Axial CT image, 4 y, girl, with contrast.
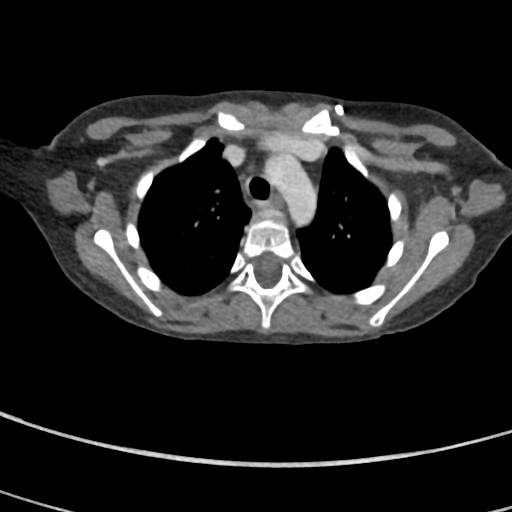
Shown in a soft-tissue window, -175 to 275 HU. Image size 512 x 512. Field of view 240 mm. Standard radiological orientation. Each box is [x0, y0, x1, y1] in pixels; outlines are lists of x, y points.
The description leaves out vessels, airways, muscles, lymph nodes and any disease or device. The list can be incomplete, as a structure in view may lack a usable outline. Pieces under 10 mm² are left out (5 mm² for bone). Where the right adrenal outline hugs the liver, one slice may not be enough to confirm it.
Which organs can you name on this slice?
Spinal canal, right lung, left lung and esophagus.
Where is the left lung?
Outline 334,148 385,201 391,238 385,258 369,284 343,293 332,291 316,280 302,260 299,239 299,232 309,228 316,218 324,163.
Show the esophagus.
At [272, 192, 284, 210].
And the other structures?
- Spinal canal: [254, 252, 280, 287]
- Right lung: outline 212,139 221,145 219,159 232,170 249,218 241,229 235,257 227,274 206,291 192,295 172,288 156,272 140,239 138,221 154,179 165,170 185,162
- Bones: outline 99,230 105,230 110,235 113,244 113,249 117,258 147,299 160,311 159,315 156,315 150,309 149,306 132,287 114,259 94,241 94,236; [126, 224, 138, 247]; [137, 173, 152, 197]; [138, 267, 159, 290]; [179, 140, 204, 160]; [218, 112, 243, 130]; [232, 254, 244, 271]; outline 248,264 252,266 256,282 264,289 271,289 280,281 282,277 282,269 285,264 289,268 290,272 305,287 303,291 287,295 274,307 269,316 269,324 267,327 262,324 262,309 253,298 245,291 233,289 234,281 244,271; [244, 220, 292, 257]; [292, 257, 312, 279]; [302, 110, 330, 133]; [346, 147, 367, 175]; [356, 285, 384, 304]; outline 441,231 444,231 448,237 447,244 432,257 413,284 387,311 382,321 379,324 373,325 370,322 370,320 382,308 393,300 415,275 426,259 432,237 436,233; [388, 195, 400, 219]; [388, 241, 403, 266]
- Skin surface: outline 243,89 302,91 350,99 398,101 430,108 449,117 510,163 510,240 457,301 411,329 350,343 284,345 191,340 163,335 129,323 84,294 62,271 29,216 16,203 1,196 1,138 25,144 42,143 82,112 118,98